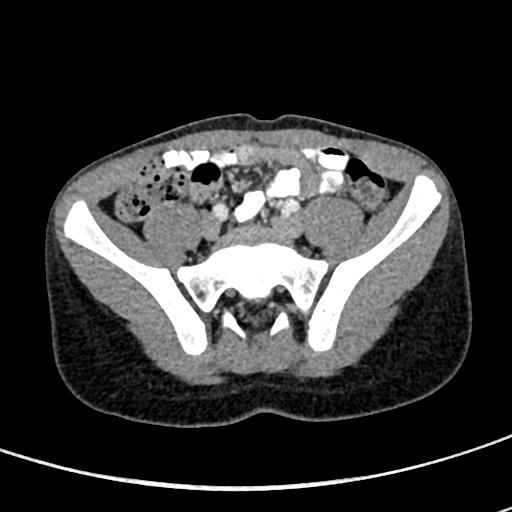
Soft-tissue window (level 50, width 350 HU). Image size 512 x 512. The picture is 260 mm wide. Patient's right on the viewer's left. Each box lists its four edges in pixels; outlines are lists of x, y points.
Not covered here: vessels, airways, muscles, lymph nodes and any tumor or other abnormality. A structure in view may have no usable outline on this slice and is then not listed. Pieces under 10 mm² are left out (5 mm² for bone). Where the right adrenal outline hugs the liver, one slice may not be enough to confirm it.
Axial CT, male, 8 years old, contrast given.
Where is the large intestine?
Outline (155, 156) (163, 159) (166, 168) (178, 172) (187, 172) (188, 188) (185, 198) (179, 204) (158, 207) (140, 222) (124, 221) (117, 215) (114, 208) (116, 196) (132, 175); left=345, top=157, right=388, bottom=214.
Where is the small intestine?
Outline (247, 142) (268, 146) (328, 144) (340, 147) (347, 152) (343, 184) (333, 193) (268, 201) (250, 219) (236, 224) (230, 221) (229, 216) (244, 195) (251, 190) (263, 191) (277, 173) (270, 160) (259, 165) (225, 166) (221, 189) (204, 204) (188, 201) (190, 173) (185, 169) (171, 169) (164, 161) (163, 152) (167, 149) (213, 149).
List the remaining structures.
Bones: outline (78, 201) (85, 203) (96, 224) (119, 250) (141, 264) (165, 268) (169, 272) (180, 293) (204, 325) (206, 345) (200, 353) (191, 354) (185, 351) (171, 320) (140, 282) (105, 257) (65, 234) (66, 219) (72, 206); outline (266, 243) (290, 248) (303, 258) (327, 264) (311, 304) (305, 310) (296, 304) (284, 285) (276, 284) (262, 297) (247, 297) (234, 287) (228, 287) (221, 292) (212, 308) (205, 311) (178, 277) (177, 272) (181, 267) (200, 264) (221, 249); left=223, top=313, right=244, bottom=336; left=271, top=312, right=287, bottom=334; outline (418, 176) (425, 176) (432, 181) (440, 195) (439, 201) (411, 235) (358, 280) (343, 305) (331, 346) (325, 350) (315, 350) (308, 341) (309, 321) (335, 269) (342, 262) (369, 251) (391, 231) (408, 202)
Skin surface: outline (232, 113) (265, 118) (305, 115) (350, 126) (412, 146) (441, 169) (451, 185) (461, 214) (472, 299) (469, 348) (460, 368) (443, 387) (415, 403) (355, 419) (312, 422) (265, 414) (230, 425) (204, 428) (162, 427) (121, 419) (87, 406) (66, 387) (52, 353) (44, 272) (46, 224) (57, 194) (76, 172) (115, 150) (188, 122)